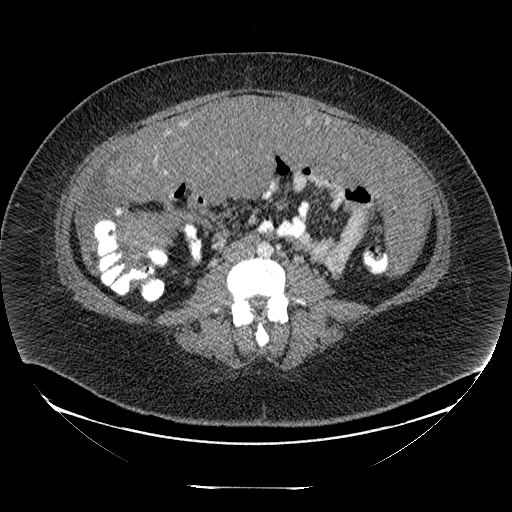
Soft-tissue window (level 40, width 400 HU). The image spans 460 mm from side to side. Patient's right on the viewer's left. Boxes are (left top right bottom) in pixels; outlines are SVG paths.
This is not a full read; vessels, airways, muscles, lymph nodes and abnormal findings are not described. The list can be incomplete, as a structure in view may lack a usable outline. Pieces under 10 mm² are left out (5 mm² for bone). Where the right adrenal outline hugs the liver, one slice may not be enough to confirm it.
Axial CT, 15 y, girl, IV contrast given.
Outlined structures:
- Large bowel: outline M119 205L123 206L124 211L116 224L115 233L119 245L126 253L138 248H156L166 256V263L158 274L166 284V290L158 298L147 299L136 292L121 295L108 288L100 280L94 228L101 218L109 217L115 206Z; (361 240 387 274)
- Small bowel: (171 180 187 202); (182 222 202 267); (194 194 209 207); outline M275 153L295 168L309 165L316 174L327 180L363 186L372 195L373 217L363 239L350 254L342 277L337 281L305 252L293 249L285 238L266 237L255 231L265 215L270 216L275 224L291 218L303 199L311 203L305 229L313 238L337 239L344 230L346 212L341 206L332 211L329 209L330 191L308 184L299 193L281 188L268 198L261 197L273 169Z
- Bone: outline M261 257L275 262L283 270V293L288 301L286 306L287 320L284 322L271 320L267 313L270 296L258 293L245 299L250 307L252 320L238 326L233 320L232 305L234 296L228 288L227 277L232 268L239 262Z; (256 324 268 345)
- Body surface (skin): outline M218 52H293L355 66L414 97L450 131L490 197L511 257V286L504 317L492 354L479 374L389 411L336 425L215 427L175 423L117 407L22 358L2 296L0 229L12 191L26 165L51 130L76 105L109 82L159 62Z